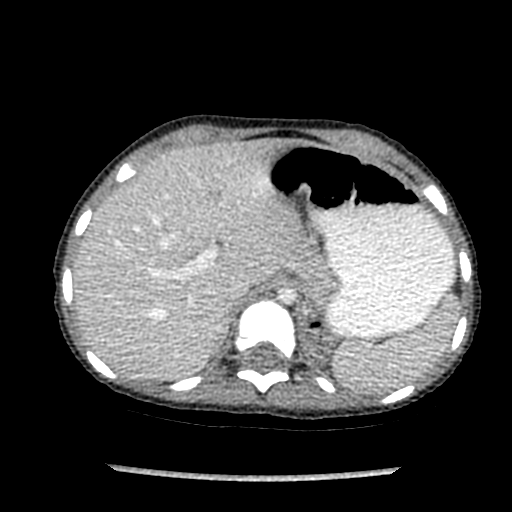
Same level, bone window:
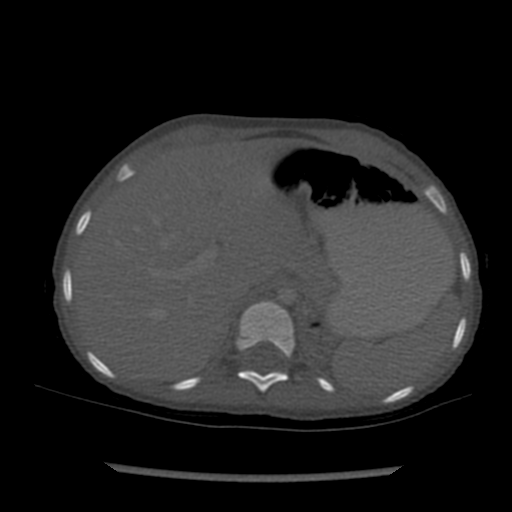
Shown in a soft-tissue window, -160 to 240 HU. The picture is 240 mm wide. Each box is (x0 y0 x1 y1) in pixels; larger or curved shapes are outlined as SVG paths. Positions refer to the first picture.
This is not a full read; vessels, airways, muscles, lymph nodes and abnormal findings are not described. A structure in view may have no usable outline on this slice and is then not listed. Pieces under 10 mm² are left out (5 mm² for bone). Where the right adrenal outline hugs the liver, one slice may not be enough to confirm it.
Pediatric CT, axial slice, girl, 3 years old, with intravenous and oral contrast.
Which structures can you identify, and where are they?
| Organ or tissue | Where |
|---|---|
| Liver | outline M260 138L284 140L271 149L268 174L275 191L293 212L305 234L302 251L289 264L253 283L227 307L225 337L212 358L199 370L178 378H133L116 372L84 338L72 293L76 256L95 212L121 184L139 171L152 154L191 143Z |
| Vertebral canal | (246 340 280 375) |
| Stomach | outline M293 142L326 145L381 162L409 180L450 231L456 250V278L421 325L384 338L332 340L326 336L322 312L337 281L327 259L325 240L310 220L307 194L301 188L283 194L273 182L274 155L281 146Z |
| Pancreas | (293 242 331 300) |
| Large bowel | (298 300 331 372) |
| Spleen | outline M452 290L459 309L451 339L441 359L428 374L382 393L353 391L337 380L331 363L338 347L349 343L372 344L396 340L412 334L430 320Z |
| Bone | (62 269 72 301); (75 210 91 234); (87 351 114 378); (117 164 135 181); (173 377 199 390); (236 301 295 356); outline M245 370H253L260 375H265L272 371L281 372L286 374L288 378L283 381H277L271 384L265 391H261L252 382L238 376V372Z; (317 377 333 392); (383 385 413 403); (423 185 446 213); (452 318 466 349); (459 252 470 280) |
| Body surface (skin) | outline M200 114L352 122L394 139L430 169L453 199L469 232L480 288L479 317L473 338L457 367L443 383L422 398L384 413L294 420L161 407L114 391L84 368L64 338L54 301V259L64 226L85 189L122 150L166 122Z |